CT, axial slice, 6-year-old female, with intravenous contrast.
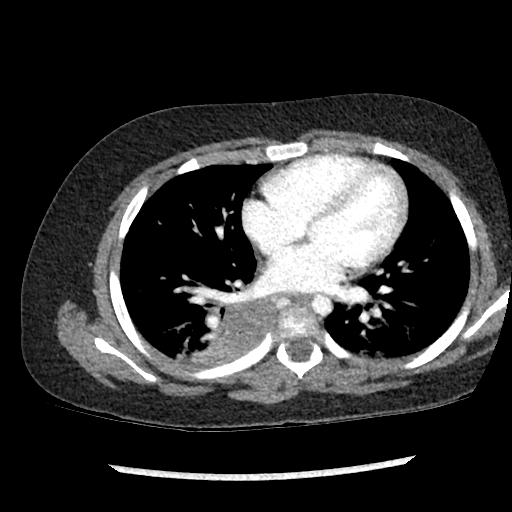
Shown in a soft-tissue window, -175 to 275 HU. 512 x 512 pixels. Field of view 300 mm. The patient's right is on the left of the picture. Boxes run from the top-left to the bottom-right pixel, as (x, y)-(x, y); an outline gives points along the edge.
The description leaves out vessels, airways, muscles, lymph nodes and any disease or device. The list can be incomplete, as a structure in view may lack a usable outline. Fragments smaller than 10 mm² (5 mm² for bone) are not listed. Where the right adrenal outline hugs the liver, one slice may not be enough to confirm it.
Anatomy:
| Structure | Location |
|---|---|
| Spinal canal | (286, 336)-(313, 361) |
| Right lung | outline (260, 164) (268, 168) (250, 185) (239, 208) (241, 229) (255, 259) (250, 278) (229, 279) (223, 271) (224, 286) (220, 288) (182, 271) (178, 278) (181, 282) (171, 289) (171, 294) (186, 295) (183, 301) (198, 306) (200, 314) (159, 333) (163, 335) (175, 330) (177, 336) (186, 327) (190, 327) (192, 332) (198, 327) (203, 331) (196, 337) (189, 333) (176, 351) (164, 351) (146, 338) (130, 314) (122, 292) (122, 253) (132, 223) (142, 207) (165, 184) (183, 174) (209, 166) with a hole (223, 203) (234, 212) (228, 217) (224, 240) (220, 242) (213, 225) (221, 222) (219, 210) with a hole (190, 216) (204, 235) (202, 238) (191, 230); 52.5 cm² |
| Left lung | outline (337, 306) (340, 306) (345, 312) (359, 309) (357, 321) (360, 324) (360, 329) (356, 333) (352, 333) (348, 337) (360, 338) (366, 344) (351, 349) (349, 347) (341, 345) (330, 334) (330, 332) (326, 328) (326, 320) (336, 309); outline (397, 160) (416, 168) (447, 199) (463, 233) (469, 258) (467, 290) (455, 316) (432, 341) (405, 353) (393, 353) (391, 346) (386, 351) (369, 347) (373, 345) (368, 336) (370, 332) (384, 327) (391, 329) (384, 311) (398, 315) (396, 306) (387, 297) (397, 288) (384, 282) (371, 292) (362, 284) (370, 276) (381, 277) (388, 282) (391, 269) (395, 268) (401, 274) (419, 271) (412, 269) (405, 257) (387, 265) (410, 219) (408, 186) (394, 166) with a hole (397, 299) (414, 301) (427, 309) (398, 304) with a hole (403, 321) (420, 328) (410, 331) (410, 342) (401, 325); 39.9 cm² |
| Heart | outline (323, 152) (361, 155) (390, 167) (405, 185) (408, 210) (405, 223) (391, 248) (363, 276) (329, 291) (302, 292) (281, 287) (267, 279) (260, 266) (259, 253) (242, 224) (241, 212) (244, 200) (254, 191) (266, 171) (288, 160); 62.1 cm² |
| Esophagus | (292, 295)-(311, 305) |
| Bones | outline (96, 338) (100, 338) (107, 342) (116, 350) (126, 356) (141, 370) (152, 375) (154, 379) (149, 380) (145, 378) (124, 359) (117, 355) (101, 351) (98, 349) (94, 342); outline (112, 274) (114, 274) (117, 278) (123, 302) (133, 328) (143, 347) (143, 351) (134, 345) (118, 321) (110, 294) (110, 276); outline (144, 188) (146, 190) (145, 198) (131, 221) (126, 232) (124, 235) (121, 236) (120, 224) (122, 217) (133, 198) (140, 190); (179, 159)-(197, 172); outline (268, 334) (271, 337) (271, 344) (268, 350) (260, 359) (247, 367) (218, 377) (198, 377) (196, 375) (204, 370) (221, 366) (240, 358) (257, 347); (266, 143)-(306, 159); outline (281, 345) (284, 346) (287, 356) (292, 362) (306, 362) (310, 358) (315, 346) (317, 346) (321, 352) (321, 359) (318, 363) (307, 370) (301, 376) (299, 376) (279, 360) (277, 352); (283, 316)-(305, 334); (325, 335)-(347, 357); (374, 143)-(405, 159); outline (464, 312) (466, 313) (466, 316) (462, 328) (453, 340) (441, 352) (425, 363) (414, 367) (408, 366) (408, 364) (421, 355) (434, 342) (440, 338); outline (452, 195) (456, 196) (467, 210) (475, 235) (474, 245) (471, 245) (469, 243) (464, 229) (456, 214) (451, 200); outline (503, 294) (506, 294) (507, 297) (505, 304) (500, 309) (492, 313) (471, 335) (467, 337) (465, 335) (466, 331) |
| Skin surface | outline (357, 93) (411, 96) (456, 112) (475, 127) (495, 168) (510, 213) (510, 300) (487, 363) (465, 396) (428, 409) (332, 423) (175, 429) (141, 425) (76, 407) (51, 395) (34, 379) (24, 361) (20, 338) (24, 270) (36, 233) (58, 189) (74, 166) (101, 139) (135, 118) (167, 108) |